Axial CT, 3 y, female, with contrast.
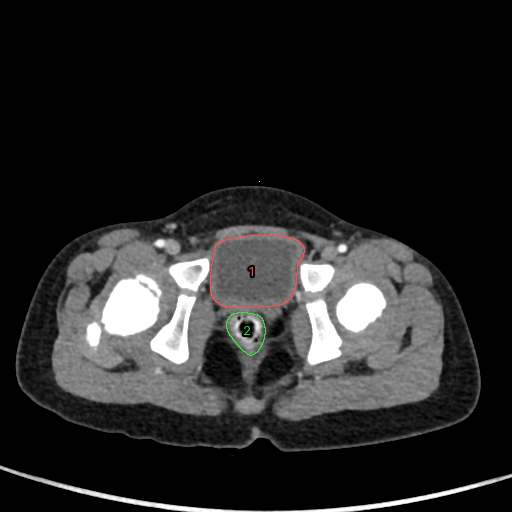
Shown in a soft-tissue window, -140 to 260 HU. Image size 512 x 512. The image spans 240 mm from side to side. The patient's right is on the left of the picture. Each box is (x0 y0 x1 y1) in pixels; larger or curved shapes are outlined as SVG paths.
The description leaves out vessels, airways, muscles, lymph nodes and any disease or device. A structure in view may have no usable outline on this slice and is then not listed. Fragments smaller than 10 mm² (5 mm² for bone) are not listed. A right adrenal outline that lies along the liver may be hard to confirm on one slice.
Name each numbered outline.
1: bladder
2: rectum
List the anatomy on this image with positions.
[{"structure": "head of the right femur", "location": ["outline M135 273L145 274L159 286L162 294L161 317L147 330L140 333L117 335L106 332L97 347H90L85 337L87 324L100 316L114 286L125 276Z"]},
{"structure": "bladder", "location": ["outline M247 235L287 236L303 245L295 289L286 302L272 306L230 307L213 299L210 272L215 245L225 239Z"]},
{"structure": "rectum", "location": ["(226 312 265 355)"]},
{"structure": "head of the left femur", "location": ["(335 281 386 333)"]},
{"structure": "remaining bones", "location": ["outline M181 294L193 296L195 300L189 313L187 325L188 357L185 361L176 363L154 351L151 348L150 342L157 333L170 322L176 308L178 297Z", "(169 258 209 291)", "(300 264 334 292)", "(306 299 341 364)"]},
{"structure": "body surface (skin)", "location": ["outline M232 186H269L298 194L344 220L410 246L434 264L459 301L475 348L479 365V394L471 412L458 423L439 431L379 447L339 453H286L262 442L235 449L170 447L87 429L35 403L18 381L16 350L30 301L52 259L69 242L87 232L122 222L158 218L203 194Z"]}]